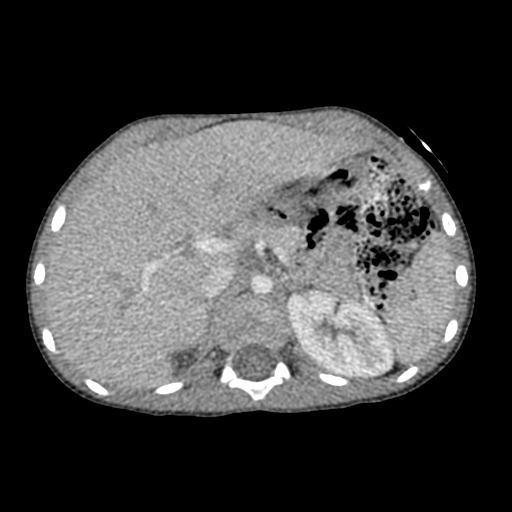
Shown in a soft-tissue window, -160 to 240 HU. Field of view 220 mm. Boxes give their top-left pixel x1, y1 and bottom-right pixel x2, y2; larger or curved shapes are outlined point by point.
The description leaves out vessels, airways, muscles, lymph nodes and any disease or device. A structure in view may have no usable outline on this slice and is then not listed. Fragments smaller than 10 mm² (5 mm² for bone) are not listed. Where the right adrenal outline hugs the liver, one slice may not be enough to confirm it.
CT, axial slice, boy, 2 years old, IV and oral contrast given.
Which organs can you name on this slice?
Vertebral canal, liver, spleen, stomach, pancreas, duodenum, large bowel and left kidney.
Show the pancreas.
Outline [248, 225, 271, 229, 296, 227, 299, 230, 299, 246, 295, 262, 291, 265, 287, 265, 269, 246, 254, 240, 242, 241, 233, 237, 235, 230].
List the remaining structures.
- Vertebral canal: x1=235 y1=342 x2=274 y2=377
- Liver: outline [240, 121, 350, 132, 374, 142, 363, 151, 346, 155, 272, 190, 228, 219, 200, 243, 205, 250, 225, 252, 228, 259, 202, 277, 200, 291, 208, 303, 203, 328, 182, 350, 168, 379, 152, 385, 124, 385, 94, 375, 64, 351, 52, 329, 47, 309, 48, 270, 70, 214, 99, 175, 128, 153, 149, 144, 183, 138, 213, 126]
- Spleen: outline [437, 233, 446, 237, 451, 254, 454, 289, 451, 310, 437, 343, 418, 360, 404, 363, 395, 353, 387, 324, 388, 308, 400, 281, 421, 248, 430, 236]
- Stomach: outline [349, 159, 359, 160, 363, 167, 361, 178, 355, 187, 308, 204, 299, 203, 290, 196, 288, 189, 293, 183, 324, 168]
- Duodenum: outline [279, 192, 283, 192, 301, 209, 300, 217, 294, 223, 283, 226, 250, 220, 238, 225, 228, 237, 222, 234, 222, 228, 233, 219]
- Large bowel: outline [376, 147, 389, 154, 406, 172, 439, 223, 423, 240, 402, 272, 383, 314, 366, 301, 313, 288, 299, 275, 303, 245, 300, 222, 314, 206, 358, 189, 368, 174, 366, 157]
- Left kidney: outline [299, 292, 320, 294, 336, 305, 357, 302, 375, 313, 391, 345, 392, 364, 377, 375, 356, 376, 335, 373, 315, 362, 303, 349, 290, 324, 287, 301]
- Bone: x1=34 y1=263 x2=45 y2=284; x1=43 y1=329 x2=54 y2=351; x1=51 y1=206 x2=65 y2=231; x1=86 y1=379 x2=107 y2=394; x1=156 y1=382 x2=181 y2=393; outline [279, 363, 282, 363, 285, 366, 289, 376, 287, 378, 282, 377, 281, 383, 272, 386, 263, 397, 259, 399, 254, 399, 244, 389, 240, 387, 231, 387, 228, 381, 223, 382, 221, 380, 224, 369, 228, 366, 233, 371, 235, 376, 239, 379, 251, 382, 261, 382, 274, 375, 276, 367]; x1=320 y1=374 x2=346 y2=385; x1=398 y1=367 x2=417 y2=381; x1=421 y1=182 x2=429 y2=188; x1=442 y1=213 x2=455 y2=235; x1=444 y1=320 x2=457 y2=341; x1=455 y1=265 x2=467 y2=285
- Body surface (skin): outline [320, 106, 363, 112, 399, 134, 435, 168, 461, 215, 473, 251, 475, 299, 465, 336, 447, 364, 420, 386, 397, 397, 336, 409, 291, 413, 256, 411, 205, 417, 153, 415, 102, 405, 67, 387, 50, 369, 34, 339, 26, 301, 26, 271, 44, 213, 80, 162, 118, 129, 149, 116, 267, 112]